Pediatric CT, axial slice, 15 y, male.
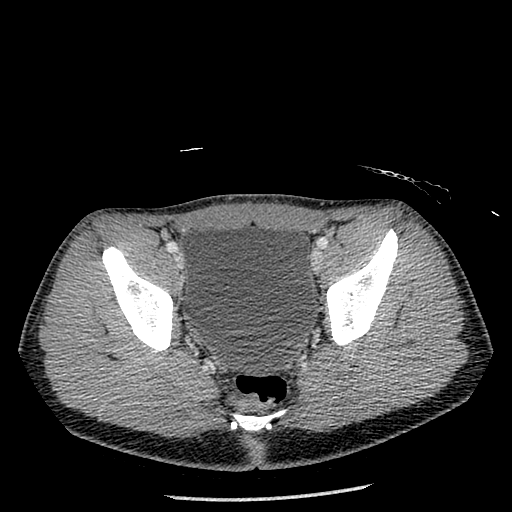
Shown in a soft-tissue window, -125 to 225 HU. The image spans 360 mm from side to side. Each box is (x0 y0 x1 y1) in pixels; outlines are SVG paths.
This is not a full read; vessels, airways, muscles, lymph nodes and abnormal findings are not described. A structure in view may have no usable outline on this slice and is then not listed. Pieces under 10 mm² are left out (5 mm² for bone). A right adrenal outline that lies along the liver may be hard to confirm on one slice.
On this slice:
| Structure | Location |
|---|---|
| Urinary bladder | outline M246 227L298 230L307 234L310 240L309 266L316 292V316L295 359L268 371H236L222 365L195 333L184 314L186 269L180 248L181 237L189 231Z |
| Rectum | (230 374 289 412) |
| Skeleton | outline M109 248L119 250L134 272L165 291L171 298L173 307L171 337L166 348L153 349L145 344L131 328L118 303L102 260V255Z; outline M280 411L282 412L280 415H275L270 419L269 428L263 426L258 429H246L237 421L235 417L237 414L255 417L271 416Z; outline M391 230L397 237V255L371 324L364 334L345 344H339L332 336L326 294L333 284L364 267Z |
| Outer skin contour | outline M222 194H289L324 200L388 198L403 202L418 212L441 235L456 257L491 341L489 358L469 396L442 416L376 447L333 461L276 471L222 473L177 467L119 453L71 432L39 391L20 353V337L28 310L55 252L69 232L85 216L97 210L159 208Z |